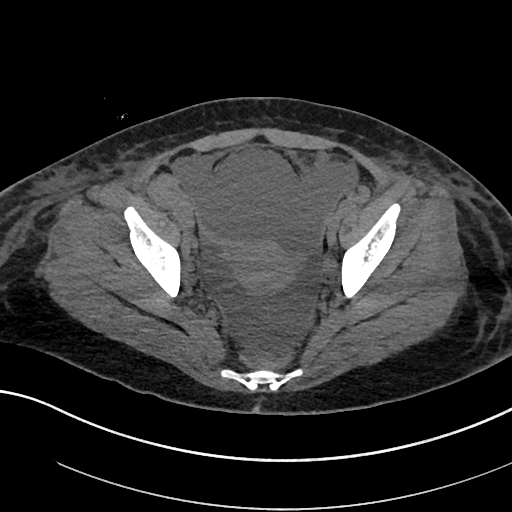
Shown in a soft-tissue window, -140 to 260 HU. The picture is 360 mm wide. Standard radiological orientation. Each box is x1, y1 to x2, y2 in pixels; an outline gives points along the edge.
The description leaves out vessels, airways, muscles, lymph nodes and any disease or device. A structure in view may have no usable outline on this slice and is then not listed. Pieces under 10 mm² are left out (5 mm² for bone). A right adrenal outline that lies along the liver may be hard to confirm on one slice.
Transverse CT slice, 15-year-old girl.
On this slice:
Gonads (ovaries): outline [163, 173, 169, 173, 177, 179, 191, 201, 190, 206, 183, 203, 179, 203, 173, 209, 167, 209, 158, 204, 150, 196, 149, 188, 152, 181, 158, 175]; outline [362, 183, 365, 184, 370, 190, 370, 198, 365, 203, 356, 202, 348, 197, 348, 195, 355, 191]; about 6.8 cm² on this slice. The small intestine is at outline [181, 206, 190, 209, 194, 213, 197, 223, 199, 249, 198, 256, 195, 260, 195, 279, 193, 279, 187, 271, 181, 253, 182, 226, 177, 218, 178, 209]; about 5.3 cm² on this slice. The uterus and cervix are at outline [213, 235, 236, 240, 268, 238, 283, 248, 305, 252, 308, 260, 300, 274, 283, 290, 271, 295, 253, 296, 247, 293, 237, 281, 229, 262, 213, 244, 211, 239]; about 18.6 cm² on this slice. The rectum is at outline [243, 351, 290, 352, 293, 356, 290, 362, 280, 369, 254, 369, 247, 366, 240, 360, 240, 353]; about 4.3 cm² on this slice. Skeleton at outline [128, 207, 132, 207, 144, 223, 177, 252, 180, 262, 180, 281, 176, 295, 171, 296, 138, 259, 131, 244, 130, 228, 124, 216, 124, 212]; outline [225, 370, 229, 370, 236, 374, 250, 374, 257, 371, 268, 371, 283, 376, 288, 375, 297, 370, 300, 370, 301, 373, 299, 375, 294, 375, 290, 377, 276, 389, 270, 388, 270, 385, 272, 383, 270, 381, 258, 382, 257, 386, 254, 389, 250, 389, 245, 384, 233, 377, 223, 376, 222, 372]; outline [395, 203, 399, 206, 399, 211, 395, 220, 395, 232, 389, 249, 362, 286, 352, 296, 348, 297, 344, 293, 341, 275, 344, 254, 363, 238]. Outer skin contour: outline [242, 96, 295, 98, 346, 108, 386, 122, 448, 156, 510, 210, 511, 356, 450, 385, 366, 409, 322, 415, 247, 415, 198, 409, 137, 393, 41, 351, 1, 343, 1, 189, 127, 126, 202, 102].